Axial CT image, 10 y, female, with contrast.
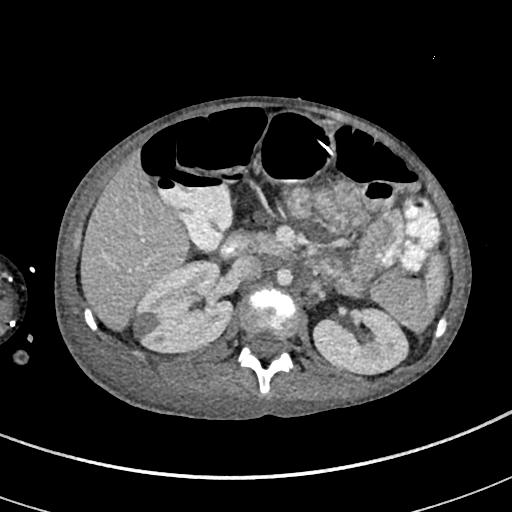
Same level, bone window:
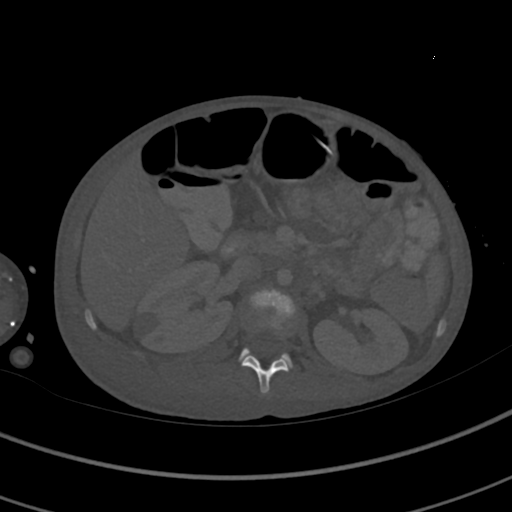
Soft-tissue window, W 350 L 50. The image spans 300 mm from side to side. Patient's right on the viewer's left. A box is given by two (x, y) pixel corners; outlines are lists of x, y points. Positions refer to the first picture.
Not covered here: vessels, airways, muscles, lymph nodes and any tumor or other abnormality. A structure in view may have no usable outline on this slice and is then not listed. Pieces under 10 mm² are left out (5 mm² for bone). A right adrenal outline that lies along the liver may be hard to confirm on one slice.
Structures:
[{"structure": "liver", "location": ["outline (136, 149) (139, 150) (138, 162) (144, 175) (185, 232) (189, 249) (182, 264) (143, 292) (135, 303) (130, 321) (119, 331) (106, 325) (90, 306) (82, 287) (81, 261) (92, 214) (112, 178)"]},
{"structure": "right kidney", "location": ["outline (201, 260) (215, 263) (219, 275) (187, 309) (207, 312) (220, 301) (230, 301) (232, 312) (224, 330) (206, 345) (186, 352) (163, 353) (141, 344) (133, 334) (138, 302) (168, 274)"]},
{"structure": "large intestine", "location": ["outline (245, 105) (263, 106) (267, 110) (267, 124) (245, 177) (231, 188) (233, 220) (215, 252) (209, 255) (194, 245) (181, 222) (154, 188) (142, 168) (140, 149) (146, 138) (165, 126)", "outline (328, 121) (352, 124) (388, 144) (418, 169) (423, 180) (421, 187) (416, 191) (406, 192) (384, 181) (359, 184) (342, 174) (334, 166) (336, 147)", "outline (392, 267) (397, 267) (404, 272) (418, 274) (422, 278) (425, 289) (424, 305) (433, 309) (435, 316) (431, 325) (420, 334) (416, 334) (402, 325) (370, 299) (370, 290) (376, 279) (384, 271)"]},
{"structure": "duodenum", "location": ["outline (231, 232) (240, 232) (247, 235) (267, 238) (288, 248) (309, 255) (332, 255) (341, 261) (341, 266) (332, 281) (325, 281) (311, 266) (306, 266) (286, 257) (256, 251) (246, 251) (233, 258) (225, 258) (220, 255) (219, 250) (223, 239)"]},
{"structure": "small intestine", "location": ["(241, 190)-(257, 208)", "outline (338, 176) (359, 186) (380, 182) (404, 194) (419, 192) (434, 203) (441, 220) (442, 237) (422, 274) (390, 265) (374, 277) (364, 298) (336, 291) (334, 283) (342, 270) (342, 261) (353, 251) (357, 237) (345, 236) (318, 215) (309, 221) (291, 216) (282, 198) (282, 187) (315, 188)"]},
{"structure": "pancreas", "location": ["(246, 230)-(275, 239)"]},
{"structure": "spinal canal", "location": ["outline (261, 333) (269, 333) (277, 337) (282, 343) (281, 350) (278, 353) (268, 357) (254, 354) (251, 350) (250, 343) (254, 336)"]},
{"structure": "stomach", "location": ["outline (285, 108) (299, 110) (319, 120) (328, 130) (333, 143) (333, 157) (329, 165) (316, 178) (300, 185) (270, 181) (263, 174) (259, 162) (260, 143) (268, 128) (270, 116) (273, 112)"]},
{"structure": "left kidney", "location": ["outline (364, 307) (377, 308) (390, 316) (402, 330) (409, 346) (407, 356) (400, 363) (374, 375) (353, 373) (332, 365) (319, 352) (313, 340) (313, 330) (317, 323) (323, 319) (330, 319) (347, 329) (360, 344) (370, 343) (376, 335) (364, 323) (357, 327) (350, 316) (352, 309)"]},
{"structure": "spleen", "location": ["outline (435, 254) (438, 254) (440, 256) (444, 267) (444, 283) (443, 288) (434, 304) (428, 306) (426, 273) (430, 259)"]},
{"structure": "bones", "location": ["(86, 312)-(95, 327)", "outline (244, 349) (247, 349) (249, 351) (263, 369) (267, 369) (275, 360) (283, 354) (286, 354) (289, 357) (291, 361) (291, 366) (285, 371) (280, 370) (274, 373) (269, 380) (268, 389) (265, 392) (263, 392) (260, 389) (260, 383) (255, 371) (250, 367) (243, 365) (240, 361) (240, 355)", "outline (263, 290) (275, 290) (287, 296) (293, 304) (293, 312) (278, 326) (273, 325) (271, 322) (271, 317) (275, 311) (273, 307) (259, 307) (255, 306) (252, 303) (252, 296) (257, 292)", "(437, 321)-(444, 334)"]},
{"structure": "skin surface", "location": ["(1, 256)-(27, 343)", "(14, 348)-(27, 362)", "outline (261, 97) (294, 98) (338, 108) (395, 137) (419, 157) (449, 197) (469, 247) (471, 285) (459, 329) (440, 359) (415, 381) (392, 395) (354, 407) (303, 417) (235, 421) (173, 417) (133, 407) (104, 390) (81, 369) (60, 333) (54, 302) (54, 267) (58, 233) (66, 206) (91, 167) (134, 132) (201, 104)"]}]